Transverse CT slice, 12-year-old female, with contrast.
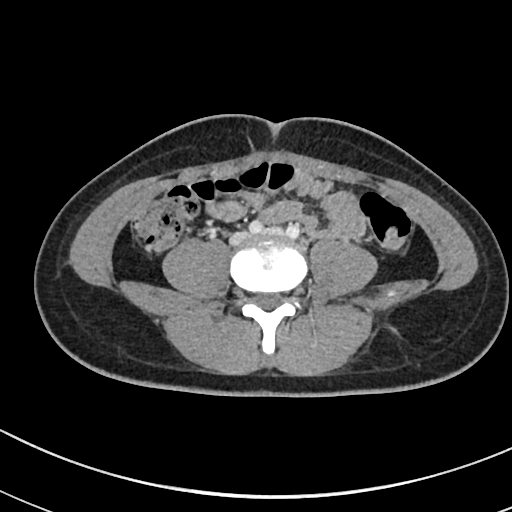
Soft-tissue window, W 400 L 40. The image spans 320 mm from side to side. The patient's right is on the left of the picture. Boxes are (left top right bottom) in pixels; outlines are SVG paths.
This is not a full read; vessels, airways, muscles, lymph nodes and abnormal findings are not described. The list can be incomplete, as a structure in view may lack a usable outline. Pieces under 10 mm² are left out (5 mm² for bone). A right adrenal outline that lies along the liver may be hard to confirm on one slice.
On this slice:
Small bowel: outline M264 160L286 162L331 181V194L342 189L353 192L356 206L365 221L363 236L357 240L314 238L298 220L275 224L261 222L253 207L234 221H220L204 212L205 202L188 183L204 177L236 175Z with a hole M283 189L314 197L328 217V226L317 230L314 227L317 218L304 213L301 210L303 203L298 200H278L259 209Z
Large bowel: outline M175 183L186 184L191 189L199 202L200 211L188 222L179 240L169 250L154 256L147 253L134 241L129 223L142 205Z; (357 190 412 254)
Bone: outline M272 247L278 249L291 248L301 255L306 265L303 278L294 287L280 291H252L238 285L230 272L233 257L242 250L255 248L261 253L267 252Z; outline M250 303L257 306L265 312H272L284 303L291 304L295 309L293 315H285L276 326L274 334V350L269 354L266 353L262 347L263 330L261 326L252 317L245 316L242 312L243 306Z
Body surface (skin): outline M218 114H246L273 121L314 116L348 122L397 145L455 189L485 220L510 271V309L497 337L483 355L461 373L416 389L330 397H237L160 389L120 381L89 369L64 351L45 327L34 293L36 259L53 220L83 186L138 147L181 124Z